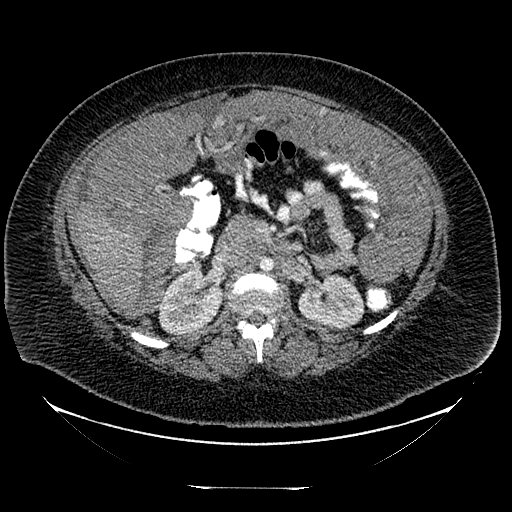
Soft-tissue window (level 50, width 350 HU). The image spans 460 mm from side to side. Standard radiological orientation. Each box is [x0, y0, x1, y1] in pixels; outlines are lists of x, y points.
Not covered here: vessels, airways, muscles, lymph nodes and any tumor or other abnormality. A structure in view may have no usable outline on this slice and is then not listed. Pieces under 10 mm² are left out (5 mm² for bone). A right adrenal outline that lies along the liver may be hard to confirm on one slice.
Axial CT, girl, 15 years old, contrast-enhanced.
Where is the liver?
Outline 80,203 132,228 142,240 142,284 135,303 127,309 117,307 106,297 79,246 74,219.
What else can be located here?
Right kidney: outline 193,268 202,271 202,276 196,286 198,294 214,290 219,291 220,302 218,309 207,324 194,331 180,334 169,333 162,328 159,319 162,298 175,278
Large intestine: outline 197,172 209,178 218,188 221,202 219,218 210,232 213,235 210,253 195,265 173,273 177,234 190,219 193,212 192,201 180,195 179,192 191,180 191,176; outline 311,147 330,150 347,158 369,177 378,190 382,203 381,215 374,229 365,229 362,226 361,221 353,211 352,208 355,202 350,199 349,192 337,185 338,177 336,175 328,175 321,170 321,163 311,150; [364, 284, 393, 312]
Duodenum: outline 225,227 227,227 235,236 243,238 256,238 262,242 273,246 282,246 293,242 300,242 303,247 300,252 293,255 287,255 283,253 260,255 229,245 219,246 217,243 218,237
Pancreas: [228, 213, 256, 236]
Small intestine: outline 259,129 275,130 294,141 299,155 292,162 279,158 276,163 267,161 261,167 255,166 254,186 269,194 268,198 275,208 277,202 285,200 286,190 301,192 304,180 321,178 326,189 340,195 346,221 355,235 354,249 358,260 355,268 341,268 323,274 315,272 309,253 323,256 335,248 325,234 322,211 314,208 306,219 285,223 235,199 236,159 245,141
Spinal canal: [249, 309, 264, 325]
Left kidney: outline 328,275 336,275 348,280 358,291 362,299 363,311 359,320 339,329 313,321 303,315 299,309 301,294 309,289 320,288 324,278
Bones: outline 133,332 153,339 160,340 167,345 164,347 155,347 141,343 132,336; [233, 274, 277, 293]; outline 241,321 253,325 256,328 259,328 267,323 269,323 272,326 272,337 266,337 262,343 261,361 257,359 256,345 254,341 251,338 243,337 242,330 238,327; [261, 308, 263, 310]; outline 394,312 396,312 394,318 384,327 377,331 369,333 365,332 367,328 373,326
Skin surface: outline 215,52 289,52 342,62 396,87 417,102 443,128 480,183 490,208 496,240 500,330 492,352 473,373 379,413 352,421 317,427 233,429 175,423 139,413 100,399 24,360 5,307 1,248 13,198 32,159 59,122 104,86 161,62